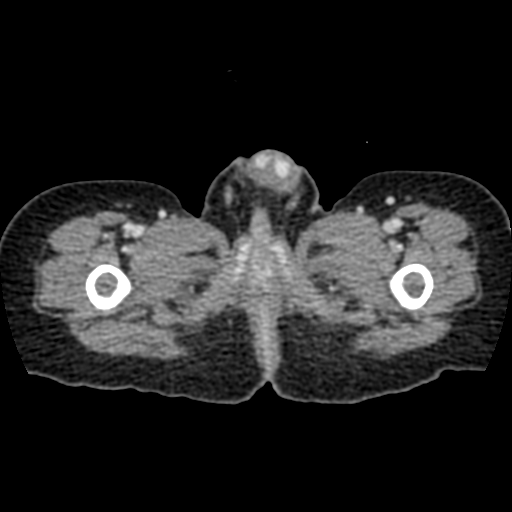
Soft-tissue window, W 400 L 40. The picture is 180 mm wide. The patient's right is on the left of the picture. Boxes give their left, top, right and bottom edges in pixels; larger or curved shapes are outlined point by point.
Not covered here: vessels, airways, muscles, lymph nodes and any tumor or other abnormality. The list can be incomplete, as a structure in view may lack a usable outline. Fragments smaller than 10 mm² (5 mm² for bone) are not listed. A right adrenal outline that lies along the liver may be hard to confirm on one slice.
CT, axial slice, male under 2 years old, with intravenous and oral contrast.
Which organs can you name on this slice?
Right proximal femur and left proximal femur.
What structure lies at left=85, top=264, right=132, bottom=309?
Right proximal femur.
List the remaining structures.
- Left proximal femur: left=390, top=263, right=433, bottom=309
- Skin surface: outline (264, 151) (282, 154) (301, 166) (315, 182) (318, 201) (327, 211) (361, 180) (380, 172) (405, 169) (459, 174) (477, 182) (504, 204) (510, 210) (511, 271) (507, 299) (510, 308) (484, 361) (470, 369) (444, 371) (437, 378) (412, 389) (351, 403) (297, 401) (276, 394) (267, 382) (244, 400) (204, 402) (148, 392) (69, 385) (48, 379) (27, 364) (1, 309) (1, 303) (4, 303) (0, 271) (1, 225) (27, 202) (50, 188) (97, 179) (129, 179) (155, 184) (174, 194) (181, 205) (197, 217) (204, 205) (204, 192) (225, 167) (243, 156)